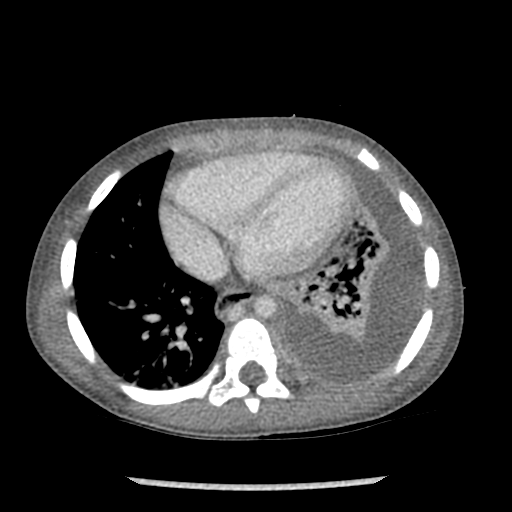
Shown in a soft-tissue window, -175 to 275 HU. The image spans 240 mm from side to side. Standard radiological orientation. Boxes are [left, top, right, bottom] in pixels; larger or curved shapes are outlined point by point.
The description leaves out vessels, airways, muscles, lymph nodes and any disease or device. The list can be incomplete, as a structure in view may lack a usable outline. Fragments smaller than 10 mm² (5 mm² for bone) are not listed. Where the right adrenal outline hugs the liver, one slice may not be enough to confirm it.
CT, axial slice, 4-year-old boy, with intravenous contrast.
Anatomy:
| Structure | Location |
|---|---|
| Spinal canal | [239, 362, 265, 385] |
| Right lung | outline 167,153 170,158 156,212 161,240 167,255 181,272 211,289 215,295 213,316 223,329 211,360 196,377 176,379 166,371 170,350 175,348 187,353 190,366 194,358 186,338 186,320 195,312 189,290 179,298 181,318 173,325 166,323 157,334 158,338 167,337 165,347 149,364 154,370 158,362 161,363 159,377 145,381 140,376 145,363 132,371 119,373 95,347 78,312 80,296 77,288 81,285 75,282 74,268 78,244 94,211 128,173 with a hole 130,297 143,305 135,310 120,311 107,302 125,304 with a hole 150,311 160,313 162,321 148,324 139,318 142,313 with a hole 145,329 150,330 151,337 143,343 139,336 |
| Heart | outline 264,150 325,156 347,172 353,201 343,231 315,263 286,278 264,283 219,284 192,276 174,259 162,232 159,212 166,184 175,174 197,162 |
| Esophagus | [215, 289, 254, 313] |
| Skeleton | [60, 240, 75, 288]; outline 68,312 71,312 76,316 91,344 94,355 94,360 92,362 80,351 70,333 67,322; [88, 172, 119, 209]; outline 216,365 218,366 217,371 202,397 191,397 170,404 147,404 133,399 121,387 122,385 125,385 154,391 181,388 198,382 205,377; outline 246,318 257,320 266,329 276,356 276,377 289,394 287,397 264,397 258,394 257,387 264,383 268,377 264,368 252,359 248,360 238,372 238,379 248,388 248,392 243,396 231,397 218,406 214,405 209,400 209,394 212,387 219,383 226,374 226,360 230,355 228,351 230,334 235,325; [245, 398, 259, 412]; [357, 149, 379, 169]; outline 427,310 431,310 432,319 429,327 430,328 421,347 405,367 398,372 395,372 395,367 409,339 422,316; [399, 191, 421, 224]; [424, 247, 439, 287] |
| Outer skin contour | outline 250,116 309,117 347,126 376,141 411,173 439,212 457,256 463,288 463,321 456,349 439,377 414,400 378,419 346,427 248,440 216,440 171,435 126,422 63,380 45,362 32,342 26,322 26,293 39,240 48,220 70,188 98,161 126,142 177,122 |